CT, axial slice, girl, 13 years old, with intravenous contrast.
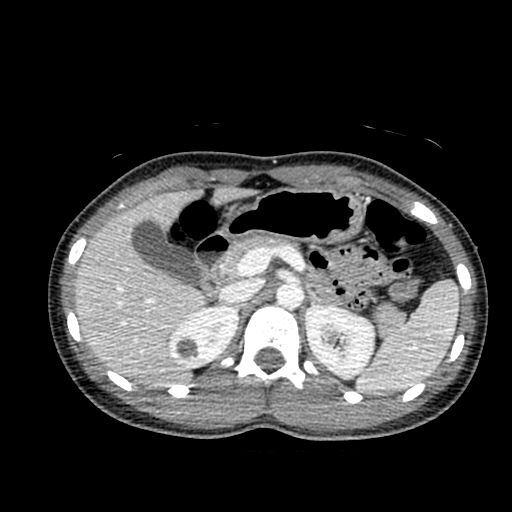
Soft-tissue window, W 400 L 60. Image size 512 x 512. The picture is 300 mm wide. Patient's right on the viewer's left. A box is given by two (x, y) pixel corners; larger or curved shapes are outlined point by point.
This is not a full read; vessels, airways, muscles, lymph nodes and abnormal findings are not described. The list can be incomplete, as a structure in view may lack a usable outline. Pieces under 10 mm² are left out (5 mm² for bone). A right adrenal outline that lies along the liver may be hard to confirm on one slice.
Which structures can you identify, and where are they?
- Liver: outline (197, 189) (203, 192) (180, 210) (168, 230) (151, 217) (142, 218) (131, 230) (130, 243) (143, 261) (184, 287) (198, 289) (206, 300) (203, 306) (184, 316) (174, 326) (166, 341) (169, 357) (191, 373) (193, 382) (170, 387) (144, 385) (105, 365) (90, 349) (77, 314) (78, 268) (94, 237) (123, 213) (161, 194); outline (222, 187) (252, 189) (256, 190) (257, 193) (254, 195) (232, 199) (219, 206) (214, 206) (210, 202) (210, 200) (214, 191) (217, 188); area 52.3 cm²
- Gallbladder: outline (144, 219) (153, 220) (161, 226) (165, 243) (191, 255) (200, 271) (198, 286) (186, 286) (177, 278) (153, 267) (139, 255) (132, 243) (132, 234) (137, 224); area 8.0 cm²
- Large bowel: outline (201, 198) (208, 201) (214, 208) (217, 214) (218, 225) (214, 231) (194, 246) (192, 254) (185, 249) (167, 243) (164, 239) (164, 232) (169, 231) (172, 228) (180, 212) (188, 203); outline (374, 198) (386, 200) (396, 206) (407, 218) (421, 223) (426, 230) (424, 244) (416, 250) (407, 251) (394, 257) (377, 247) (367, 234) (365, 225) (366, 207); outline (410, 277) (420, 277) (424, 279) (424, 283) (421, 287) (418, 297) (408, 303) (396, 303) (392, 301) (388, 297) (388, 287) (398, 280); area 17.4 cm²
- Right kidney: outline (218, 305) (235, 306) (239, 310) (237, 328) (226, 348) (217, 358) (201, 367) (187, 368) (176, 364) (169, 354) (168, 340) (178, 323) (198, 310); area 11.3 cm²
- Duodenum: outline (216, 231) (223, 233) (228, 238) (231, 243) (231, 247) (217, 264) (220, 276) (220, 286) (217, 296) (212, 299) (206, 296) (202, 290) (202, 273) (195, 261) (194, 249) (201, 241); area 5.2 cm²
- Pancreas: outline (255, 234) (265, 234) (292, 240) (300, 245) (300, 249) (287, 242) (282, 242) (271, 246) (257, 245) (250, 247) (246, 249) (237, 259) (236, 271) (238, 278) (234, 281) (224, 283) (219, 267) (220, 263) (231, 252) (235, 240); outline (383, 301) (388, 301) (401, 310) (403, 310) (407, 314) (407, 317) (401, 326) (382, 340) (378, 336) (376, 331) (374, 321) (374, 309) (380, 302); area 7.1 cm²
- Stomach: outline (275, 188) (322, 189) (355, 196) (363, 206) (359, 233) (337, 244) (303, 241) (266, 232) (254, 232) (231, 239) (221, 228) (229, 216) (239, 206) (251, 204) (258, 196); area 21.0 cm²
- Vertebral canal: outline (267, 347) (275, 348) (285, 358) (285, 362) (280, 367) (270, 373) (264, 371) (254, 360) (254, 353) (260, 349)
- Small bowel: outline (351, 242) (371, 244) (391, 258) (405, 255) (412, 261) (414, 271) (389, 283) (378, 295) (372, 296) (370, 304) (361, 310) (354, 311) (333, 303) (321, 303) (306, 277) (307, 264) (302, 244) (340, 246); area 17.9 cm²
- Left adrenal: (305, 282)-(318, 305)
- Left kidney: outline (322, 304) (343, 308) (366, 318) (373, 325) (375, 331) (373, 356) (363, 371) (353, 379) (345, 380) (335, 375) (315, 357) (309, 347) (305, 329) (306, 310); area 13.9 cm²
- Spleen: outline (447, 278) (453, 279) (457, 285) (458, 313) (450, 343) (437, 367) (426, 378) (398, 393) (367, 395) (358, 392) (356, 380) (373, 361) (380, 345) (407, 322) (427, 289); area 21.5 cm²
- Bone: (67, 312)-(80, 340); (68, 238)-(85, 264); (107, 371)-(131, 390); (168, 385)-(189, 398); (221, 357)-(233, 366); outline (267, 306) (284, 309) (296, 321) (299, 336) (297, 363) (304, 374) (300, 388) (284, 376) (266, 381) (253, 373) (239, 377) (239, 372) (235, 369) (242, 359) (244, 334) (251, 317) (257, 310) with a hole (268, 345) (277, 348) (286, 360) (283, 366) (270, 375) (263, 372) (253, 360) (256, 352); (304, 361)-(317, 374); (344, 391)-(362, 404); (402, 383)-(424, 401); outline (415, 202) (419, 202) (425, 206) (434, 215) (437, 221) (435, 223) (430, 223) (414, 215) (411, 211) (414, 207); (449, 334)-(464, 360); (457, 264)-(471, 290)
- Body surface (skin): outline (190, 150) (238, 152) (257, 157) (305, 151) (352, 152) (390, 166) (447, 206) (475, 243) (487, 283) (485, 342) (477, 368) (461, 396) (441, 415) (418, 427) (390, 435) (335, 440) (305, 439) (290, 434) (284, 428) (253, 428) (212, 438) (180, 436) (127, 425) (92, 404) (62, 364) (50, 332) (48, 275) (56, 245) (73, 218) (119, 176) (151, 158)